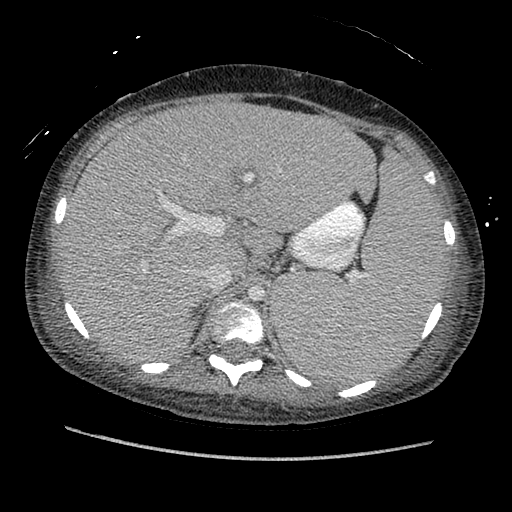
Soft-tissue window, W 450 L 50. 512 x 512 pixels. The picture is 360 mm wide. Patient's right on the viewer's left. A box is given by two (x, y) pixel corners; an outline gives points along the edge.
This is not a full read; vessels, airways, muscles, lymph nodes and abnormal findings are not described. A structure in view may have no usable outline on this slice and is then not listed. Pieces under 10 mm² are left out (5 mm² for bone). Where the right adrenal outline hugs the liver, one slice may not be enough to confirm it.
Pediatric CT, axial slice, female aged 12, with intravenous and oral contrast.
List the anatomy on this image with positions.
Liver: outline (218, 102) (239, 102) (316, 115) (353, 132) (375, 155) (376, 184) (372, 197) (368, 203) (356, 194) (339, 199) (293, 230) (257, 266) (221, 282) (199, 310) (191, 338) (180, 353) (171, 357) (145, 358) (112, 350) (90, 333) (70, 302) (62, 282) (60, 237) (78, 180) (94, 156) (128, 125) (170, 108)
Spinal canal: (221, 338)-(251, 363)
Spleen: outline (384, 144) (395, 148) (410, 162) (435, 200) (445, 248) (441, 286) (421, 335) (394, 367) (357, 380) (313, 378) (291, 362) (278, 340) (270, 313) (271, 293) (278, 279) (288, 274) (320, 272) (348, 281) (361, 276) (361, 247) (376, 208)
Stomach: outline (346, 199) (355, 203) (366, 216) (365, 230) (350, 264) (341, 271) (332, 272) (310, 267) (293, 258) (288, 251) (290, 237)
Bones: (55, 198)-(66, 223); outline (66, 303) (68, 303) (73, 308) (84, 325) (87, 331) (87, 337) (85, 337) (71, 322) (65, 310); (141, 362)-(168, 373); outline (213, 354) (223, 358) (228, 363) (233, 365) (239, 365) (257, 359) (262, 362) (262, 365) (258, 370) (244, 372) (239, 377) (237, 383) (234, 385) (232, 384) (225, 372) (214, 367) (210, 363) (209, 358); outline (231, 303) (242, 304) (243, 307) (244, 306) (254, 310) (257, 313) (261, 320) (262, 326) (262, 334) (258, 341) (249, 343) (237, 337) (233, 337) (230, 339) (226, 339) (223, 337) (230, 330) (229, 327) (235, 327) (237, 325) (238, 326) (241, 323) (237, 320) (238, 318) (245, 314) (250, 314) (246, 309) (242, 309) (243, 307) (241, 305) (239, 307) (235, 305) (230, 306); outline (287, 369) (305, 378) (310, 382) (310, 384) (308, 386) (301, 386) (297, 384) (288, 376) (285, 371); outline (370, 380) (375, 381) (375, 383) (367, 391) (355, 396) (346, 397) (339, 394) (343, 390); outline (438, 303) (441, 306) (440, 316) (433, 328) (424, 337) (422, 337) (422, 334) (428, 323) (432, 310) (434, 306); (424, 172)-(435, 183); (444, 221)-(454, 244)
Skin surface: outline (225, 64) (288, 68) (358, 88) (392, 106) (416, 124) (451, 166) (479, 227) (485, 286) (481, 314) (473, 336) (445, 378) (429, 392) (391, 407) (321, 423) (275, 426) (214, 423) (147, 407) (95, 387) (64, 370) (40, 343) (28, 314) (24, 272) (36, 205) (57, 155) (80, 127) (123, 96) (183, 72)